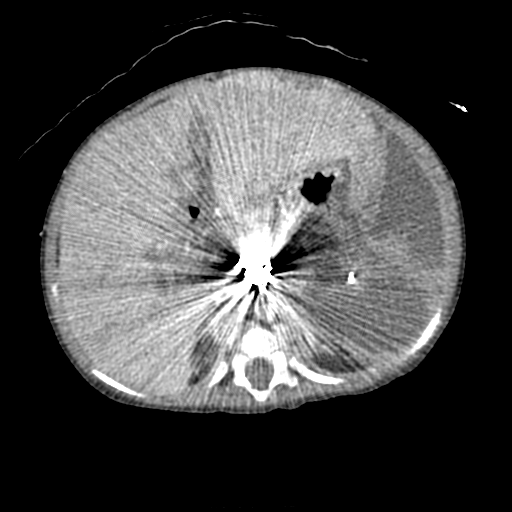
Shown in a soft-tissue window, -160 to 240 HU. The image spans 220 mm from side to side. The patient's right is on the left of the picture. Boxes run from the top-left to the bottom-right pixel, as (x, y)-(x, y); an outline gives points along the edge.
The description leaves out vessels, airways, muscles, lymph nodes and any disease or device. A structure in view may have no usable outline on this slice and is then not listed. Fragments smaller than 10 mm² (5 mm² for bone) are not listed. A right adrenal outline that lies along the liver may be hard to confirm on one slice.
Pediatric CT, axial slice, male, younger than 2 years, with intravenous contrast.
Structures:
- Liver: outline (239, 72) (260, 72) (292, 86) (328, 92) (365, 111) (374, 121) (382, 140) (377, 183) (367, 205) (355, 216) (348, 207) (351, 173) (346, 160) (323, 157) (295, 172) (282, 185) (264, 216) (247, 221) (230, 217) (214, 194) (188, 190) (164, 220) (158, 233) (165, 249) (198, 254) (204, 260) (201, 269) (201, 319) (189, 352) (191, 377) (188, 385) (178, 393) (162, 395) (141, 391) (101, 369) (81, 345) (68, 319) (59, 262) (59, 234) (66, 203) (83, 162) (113, 132) (183, 92)
- Spinal canal: (245, 359)-(273, 389)
- Spleen: outline (381, 124) (407, 142) (439, 189) (445, 209) (447, 259) (441, 300) (420, 334) (396, 358) (369, 366) (338, 353) (290, 303) (285, 288) (291, 275) (309, 258) (322, 251) (337, 250) (344, 243) (374, 197) (384, 155)
- Stomach: (288, 163)-(343, 215)
- Left adrenal gland: (303, 332)-(334, 355)
- Skeleton: (51, 282)-(58, 296); outline (93, 370) (101, 372) (137, 394) (141, 395) (128, 393) (110, 385) (99, 378) (92, 371); (208, 361)-(227, 386); outline (256, 326) (275, 335) (278, 346) (277, 350) (283, 352) (287, 362) (294, 357) (307, 369) (317, 374) (339, 378) (342, 381) (337, 383) (316, 382) (288, 363) (286, 365) (287, 373) (290, 378) (296, 379) (296, 384) (291, 386) (286, 382) (278, 383) (262, 401) (256, 399) (244, 386) (237, 385) (234, 382) (235, 371) (232, 366) (234, 356) (243, 353) (239, 347) (243, 336) (252, 327) with a hole (258, 355) (271, 360) (274, 365) (274, 374) (269, 388) (264, 391) (252, 389) (244, 375) (245, 363); outline (438, 311) (439, 321) (436, 324) (431, 335) (421, 346) (413, 352) (408, 353)
- Outer skin contour: outline (254, 66) (310, 72) (344, 82) (393, 110) (432, 146) (455, 184) (465, 227) (465, 265) (455, 308) (433, 347) (414, 368) (363, 393) (260, 413) (168, 411) (114, 400) (93, 387) (74, 367) (53, 331) (44, 304) (40, 240) (56, 184) (70, 157) (88, 134) (131, 102) (191, 76)